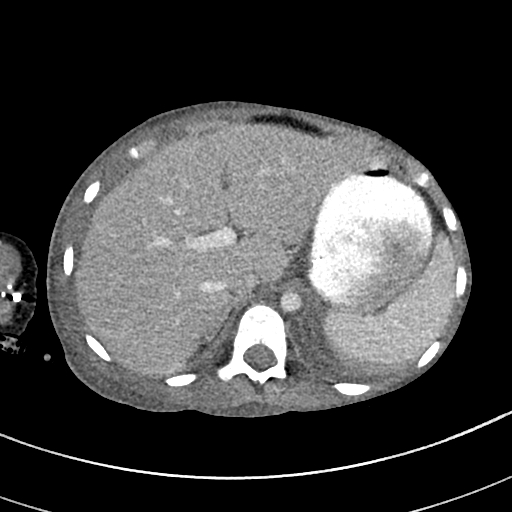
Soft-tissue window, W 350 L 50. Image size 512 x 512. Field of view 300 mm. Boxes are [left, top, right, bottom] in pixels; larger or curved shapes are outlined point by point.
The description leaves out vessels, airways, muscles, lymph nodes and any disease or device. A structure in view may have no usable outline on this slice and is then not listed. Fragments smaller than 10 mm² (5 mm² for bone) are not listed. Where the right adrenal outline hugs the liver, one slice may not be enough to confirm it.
Axial CT, 10 y, female, contrast given.
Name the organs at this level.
Liver, right adrenal, vertebral canal, stomach and spleen.
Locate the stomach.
Outline 372,168 392,170 419,193 433,222 433,245 429,261 401,294 378,309 355,313 330,306 317,295 306,279 304,258 314,217 328,189 350,174.
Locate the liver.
Outline 238,124 279,127 315,138 382,151 388,155 389,162 383,169 373,166 353,171 327,188 315,208 303,240 280,276 267,282 259,281 250,274 235,277 231,283 231,298 179,371 153,375 134,369 112,355 88,327 80,310 76,277 88,225 110,190 149,155 175,140.
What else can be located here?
- Right adrenal: outline 231,302 235,302 235,304 232,307 226,320 216,335 208,342 210,334 227,306
- Vertebral canal: outline 256,345 262,345 267,347 274,357 273,363 269,367 262,370 255,369 247,363 244,358 247,350
- Spleen: outline 440,230 449,239 455,257 453,305 441,332 415,362 396,371 359,371 341,363 330,351 324,337 325,312 335,308 350,314 368,314 393,303 427,267
- Bone: [64, 247, 73, 274]; [84, 182, 99, 201]; [86, 336, 109, 360]; [131, 148, 137, 156]; [167, 374, 194, 386]; outline 255,306 270,308 281,319 285,342 283,360 285,376 281,378 271,375 263,382 260,382 241,372 229,378 222,378 219,371 232,360 240,322 245,313 with a hole 260,339 273,350 278,363 258,373 242,359 242,356 248,347 257,343; outline 340,383 361,384 368,386 368,388 360,394 349,395 342,393 335,386; [418, 174, 427, 184]; [418, 342, 439, 366]; [444, 208, 455, 229]; [456, 268, 466, 294]
- Body surface (skin): outline 215,100 286,106 371,128 409,151 433,175 461,223 469,253 471,287 463,316 451,341 433,365 417,379 386,395 325,411 252,419 218,417 195,411 153,413 112,401 84,384 62,356 52,322 42,308 33,315 16,347 1,347 4,338 0,336 1,232 20,239 35,255 42,257 66,196 104,149 156,114